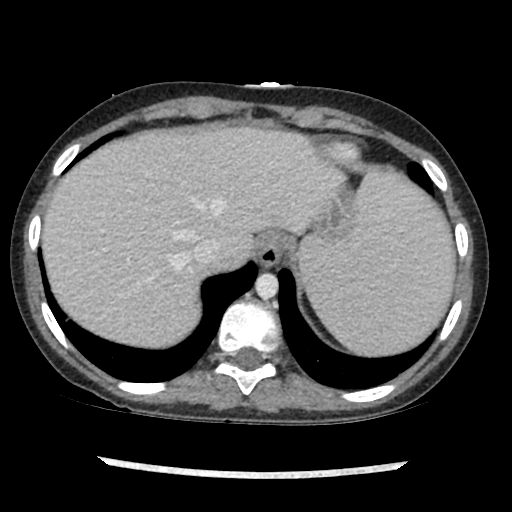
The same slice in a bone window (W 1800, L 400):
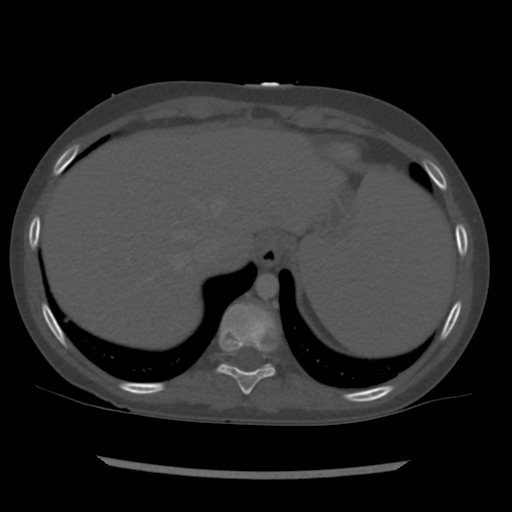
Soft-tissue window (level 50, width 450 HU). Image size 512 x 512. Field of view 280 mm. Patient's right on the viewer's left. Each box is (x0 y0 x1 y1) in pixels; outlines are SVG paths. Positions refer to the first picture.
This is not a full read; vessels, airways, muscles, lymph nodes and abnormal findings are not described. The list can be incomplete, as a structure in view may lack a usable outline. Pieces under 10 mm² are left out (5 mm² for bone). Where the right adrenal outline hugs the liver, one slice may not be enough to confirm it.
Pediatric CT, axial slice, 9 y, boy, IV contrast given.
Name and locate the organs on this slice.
Liver: outline M217 125L259 126L301 134L309 138L345 176L301 233L269 229L257 238L242 265L204 276L198 286L197 321L176 342L159 347L130 345L98 335L78 323L58 301L44 264V218L60 182L85 157L122 137L149 130Z
Right lung: outline M250 263L257 270L251 286L223 310L217 330L203 352L184 371L162 381H129L99 367L65 333L48 298L49 292L64 314L65 322L71 321L96 338L126 348L163 352L185 342L202 323L204 283L209 278L237 272Z
Vertebral canal: outline M247 346L257 350L262 358L260 365L253 369L241 368L236 365L234 360L237 352Z
Esophagus: outline M273 231H279L284 233L285 240L277 262L272 266H266L259 260L256 248L259 239L265 234Z
Left lung: outline M282 270L289 271L293 279L295 307L299 315L311 333L330 350L352 358L380 360L407 354L427 342L426 347L408 367L386 381L366 387H337L321 383L298 362L284 334L278 278Z; (409 163 430 190)
Spleen: outline M378 167L400 173L439 207L451 232L456 269L447 307L423 341L400 352L365 356L342 344L317 315L304 288L298 252L307 236L333 234L345 223L352 213L364 177Z
Stomach: outline M343 183L350 184L355 190V196L349 215L344 222L333 231L327 233L314 232L310 229L309 226L320 210L335 193L338 187Z
Heart: outline M327 140H350L355 142L360 150V158L357 166L353 169L347 170L321 151L317 146L318 142Z
Bone: (28 216 40 249); outline M43 303L47 305L63 333L67 346H65L58 340L46 323L42 313Z; outline M77 144L78 150L74 157L57 175L54 174V166L58 158L67 149Z; outline M121 383H161L163 384L164 388L152 394H135L123 390L119 386Z; outline M222 363L235 366L243 371H253L266 364H270L274 368L275 373L271 376L261 378L253 386L251 391L248 394H246L240 389L235 378L225 373H219L216 371V369Z; outline M242 303L245 305L252 304L257 306L271 316L275 326V333L273 336L267 334L261 340L263 344L270 347L272 345L273 347L271 349L266 351L252 345H244L232 351H226L221 347L219 340L224 316L232 306Z; outline M386 385L393 386V389L384 396L371 401L356 402L351 401L343 396L344 394Z; outline M423 160H429L440 169L446 181V188L444 190L441 189L430 177L424 167Z; outline M457 301L461 302V309L458 318L451 331L446 337L441 339L440 336L446 319L453 305Z; outline M458 224L463 225L468 238L467 250L465 254L462 256L458 251L455 237V228Z
Body surface (skin): outline M174 81L273 82L355 92L399 108L421 123L441 143L463 176L479 209L487 240L489 270L483 309L467 345L452 367L426 394L394 413L346 423L262 425L188 421L143 415L112 405L69 382L49 363L22 319L12 285V227L24 189L52 144L86 112L121 92Z